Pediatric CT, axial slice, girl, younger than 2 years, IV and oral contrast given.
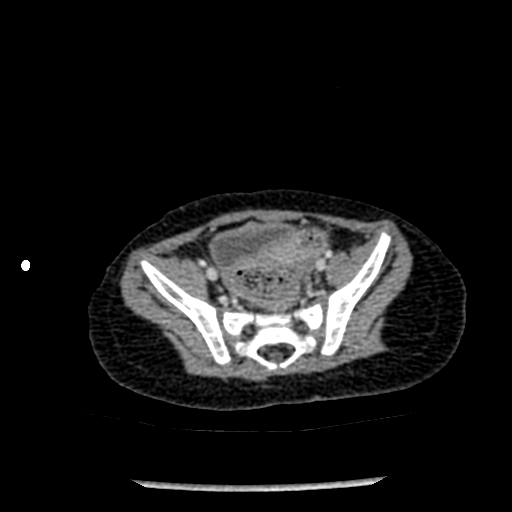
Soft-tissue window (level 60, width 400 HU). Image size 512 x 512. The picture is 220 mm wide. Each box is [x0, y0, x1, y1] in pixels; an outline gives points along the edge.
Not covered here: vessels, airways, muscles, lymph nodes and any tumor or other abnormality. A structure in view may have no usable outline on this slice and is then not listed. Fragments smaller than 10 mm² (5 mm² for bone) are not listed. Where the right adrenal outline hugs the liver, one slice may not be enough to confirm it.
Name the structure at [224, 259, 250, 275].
Uterus with cervix.
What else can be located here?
- Large bowel: outline 307,224 324,229 329,236 327,247 313,263 304,267 290,269 271,264 255,263 252,261 253,258 261,254 268,246 290,242 299,228
- Bladder: outline 250,220 262,224 292,224 296,227 296,230 293,237 288,241 268,244 256,255 242,257 225,268 219,267 210,251 210,238 219,232 238,228
- Rectum: outline 258,264 282,268 295,276 299,284 299,290 295,301 290,306 282,310 273,311 260,307 233,292 230,285 232,272 241,266
- Bone: outline 144,260 187,294 205,302 215,309 215,316 223,344 229,356 227,362 222,364 216,361 204,337 193,321 158,291 142,267 141,263; [223, 312, 253, 335]; outline 274,315 281,317 288,316 289,320 284,325 301,341 308,336 311,336 314,339 315,344 311,349 301,353 285,367 281,367 280,364 290,358 296,351 296,348 291,343 279,341 275,343 265,343 259,346 255,351 256,354 265,361 273,363 276,366 275,368 270,369 245,353 237,353 236,344 240,342 247,346 264,327 256,322 256,316 269,317; [295, 304, 322, 329]; outline 382,233 389,237 389,242 378,272 352,308 337,348 331,354 324,354 322,353 322,348 326,340 326,319 329,298 357,275 373,252
- Body surface (skin): outline 272,188 322,192 383,208 416,226 442,250 459,273 466,297 463,332 445,366 427,380 400,391 243,411 211,411 174,405 136,393 115,381 93,351 88,308 98,283 117,254 144,228 186,202 217,193